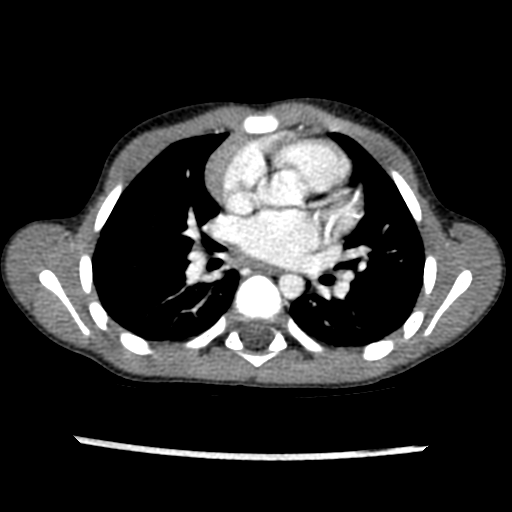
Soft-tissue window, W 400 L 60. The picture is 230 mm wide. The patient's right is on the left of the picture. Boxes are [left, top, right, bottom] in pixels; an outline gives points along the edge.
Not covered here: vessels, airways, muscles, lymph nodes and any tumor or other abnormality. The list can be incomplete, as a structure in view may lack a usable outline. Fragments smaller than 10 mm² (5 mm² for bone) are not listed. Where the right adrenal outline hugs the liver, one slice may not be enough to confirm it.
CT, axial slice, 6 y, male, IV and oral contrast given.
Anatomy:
Right lung at outline 206,134 224,135 209,155 203,172 205,187 218,211 201,224 191,211 187,214 183,233 193,240 193,244 186,255 188,263 184,283 193,287 199,283 214,282 233,270 238,276 237,285 228,308 206,329 181,339 149,339 122,326 104,308 94,284 94,251 112,210 134,178 171,144; [202, 237, 223, 251]; [207, 258, 221, 269]. Thymus at outline 238,133 247,135 249,139 228,160 221,177 219,189 215,194 210,191 206,185 206,166 214,152 228,138. Heart at outline 279,132 308,132 334,142 350,161 360,190 359,214 349,234 321,251 293,259 265,258 247,252 230,233 222,208 222,185 233,158 255,140. Spinal canal at [242, 320, 271, 347]. The esophagus is at [247, 260, 281, 274]. The left lung is at outline 336,135 354,140 385,171 405,203 423,245 422,283 409,315 390,333 360,345 334,345 322,341 302,329 289,312 292,302 305,293 315,293 327,301 343,299 357,272 366,266 368,247 345,246 348,236 364,215 364,191 362,185 354,181 352,160 335,140; [338, 258, 361, 268]. Skeleton: outline 43,270 49,270 56,277 78,317 88,329 89,333 87,335 80,329 73,316 63,302 51,290 42,284 39,279 39,274; [79, 255, 91, 292]; [89, 302, 107, 329]; [94, 185, 121, 230]; [121, 333, 150, 354]; [187, 317, 225, 348]; [226, 332, 242, 350]; [236, 278, 279, 318]; outline 277,333 279,333 282,336 286,346 260,365 255,366 239,353 240,352 242,354 254,356 263,356 269,354 271,352 269,346; [244, 115, 277, 133]; [288, 320, 321, 351]; [363, 340, 393, 360]; outline 394,171 401,176 413,192 419,204 421,213 421,217 419,220 417,220 414,217 402,196 392,175 392,172; [404, 311, 423, 339]; [424, 256, 436, 294]; outline 464,270 468,270 471,274 471,281 469,285 447,307 438,318 432,330 427,335 425,335 424,333 426,329 450,292 457,277. Outer skin contour at outline 304,97 324,98 354,106 391,127 412,149 437,196 451,209 484,227 499,244 508,265 505,283 482,320 450,347 407,371 360,387 258,389 140,382 116,375 48,338 1,287 1,243 27,224 76,211 91,194 113,147 140,123 169,110 198,103 265,102.